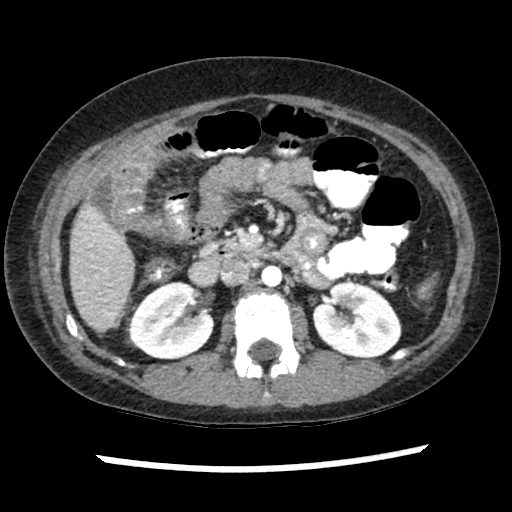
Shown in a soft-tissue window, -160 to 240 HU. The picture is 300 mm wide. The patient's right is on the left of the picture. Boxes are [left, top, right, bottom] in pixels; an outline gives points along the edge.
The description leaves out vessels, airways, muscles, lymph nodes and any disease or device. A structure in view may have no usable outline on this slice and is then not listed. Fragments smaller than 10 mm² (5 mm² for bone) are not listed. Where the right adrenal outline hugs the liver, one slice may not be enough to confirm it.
Axial CT, boy, 10 years old, contrast-enhanced.
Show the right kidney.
Outline 173,282 183,282 196,290 195,296 184,307 184,312 189,317 208,313 213,321 212,330 202,346 187,355 171,359 154,357 132,341 129,333 130,322 136,308 150,293.
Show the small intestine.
Outline 230,108 248,110 258,119 262,136 258,144 245,154 247,156 270,157 275,142 285,137 300,140 303,143 301,153 307,156 318,142 339,134 359,136 379,148 381,169 356,211 334,208 315,187 297,187 308,195 317,213 339,229 314,263 316,272 331,282 327,288 318,290 310,287 283,264 281,248 296,229 296,215 288,206 267,195 242,193 236,209 218,234 188,247 158,245 127,233 112,222 111,176 129,153 175,128 189,126 203,114.
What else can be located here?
Spinal canal: outline 259,339 268,339 274,341 279,347 279,353 277,357 268,361 258,361 254,359 249,353 249,348 255,341
Liver: outline 87,204 95,207 123,238 135,263 133,281 125,302 113,325 105,331 96,331 84,322 74,303 69,283 70,232 80,210
Spleen: outline 436,271 439,271 439,281 435,291 427,300 418,300 416,298 416,288 418,284
Duodenum: outline 229,242 274,248 280,252 283,259 281,263 277,263 260,257 226,257 220,262 218,279 214,284 207,287 198,287 192,283 187,277 189,265 195,260 209,256
Large intestine: outline 157,254 168,254 173,257 181,267 180,273 169,281 143,292 137,293 134,289 138,281 140,268 148,258; outline 277,102 294,104 316,112 328,119 337,131 332,135 311,141 306,141 293,135 280,137 266,135 260,126 259,118 270,104; outline 381,174 396,174 411,179 419,188 423,203 421,218 409,226 408,236 395,254 395,268 399,274 396,288 382,291 369,284 373,278 382,279 383,273 346,273 335,281 325,278 316,269 318,259 334,244 360,235 359,210
Left kidney: outline 342,282 354,282 374,290 386,300 395,313 400,324 400,335 397,342 383,354 374,357 347,355 332,348 319,335 312,313 319,304 331,305 341,317 350,313 350,310 342,307 329,292 334,285
Skeleton: [67, 316, 77, 335]; outline 261,293 270,296 277,295 287,306 292,330 291,338 298,354 297,365 293,373 288,371 275,377 271,375 272,367 280,362 282,347 266,337 254,341 246,351 252,363 260,367 261,375 247,377 237,372 234,363 238,341 235,333 236,307 241,299
Outer skin contour: outline 221,56 306,58 379,78 427,107 472,159 485,183 497,219 501,249 497,292 489,319 474,346 456,367 426,391 395,407 344,421 278,427 197,426 125,413 81,396 39,358 24,337 1,277 1,243 16,193 40,151 78,109 109,88 157,68